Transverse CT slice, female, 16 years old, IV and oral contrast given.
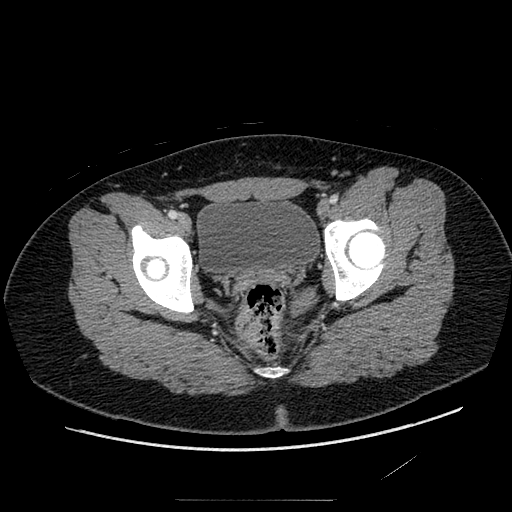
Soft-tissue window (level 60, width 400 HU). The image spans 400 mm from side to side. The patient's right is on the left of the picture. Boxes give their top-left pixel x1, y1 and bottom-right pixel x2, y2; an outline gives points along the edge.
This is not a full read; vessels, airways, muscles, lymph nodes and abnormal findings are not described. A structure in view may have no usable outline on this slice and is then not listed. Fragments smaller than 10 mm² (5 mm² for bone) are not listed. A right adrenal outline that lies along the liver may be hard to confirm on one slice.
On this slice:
- Right femoral head: outline [153, 260, 159, 260, 164, 265, 163, 273, 159, 277, 152, 277, 148, 273, 148, 264]
- Urinary bladder: outline [250, 201, 287, 202, 305, 212, 319, 236, 320, 247, 316, 257, 295, 266, 248, 267, 226, 272, 202, 268, 197, 225, 200, 210, 213, 203]
- Rectum: outline [259, 282, 269, 282, 276, 285, 284, 297, 281, 324, 284, 344, 280, 356, 272, 361, 263, 361, 258, 358, 244, 341, 238, 327, 238, 311, 242, 298, 249, 287]
- Left femoral head: outline [362, 232, 371, 232, 375, 234, 380, 238, 384, 246, 384, 253, 381, 260, 377, 264, 370, 267, 361, 267, 354, 263, 350, 257, 350, 242, 356, 235]
- Other bones: outline [137, 225, 141, 226, 152, 238, 178, 237, 189, 248, 192, 264, 190, 293, 193, 309, 191, 311, 177, 312, 156, 303, 139, 284, 133, 269, 134, 248, 131, 234] with a hole [145, 255, 162, 255, 169, 262, 172, 272, 161, 282, 154, 284, 148, 281, 139, 269, 139, 262]; outline [257, 366, 261, 368, 269, 368, 272, 366, 276, 368, 280, 367, 286, 368, 289, 371, 276, 377, 268, 377, 262, 376, 255, 372, 253, 369]; outline [361, 219, 372, 221, 377, 228, 365, 227, 353, 233, 345, 242, 343, 248, 344, 255, 353, 267, 362, 271, 373, 270, 379, 264, 382, 264, 383, 267, 377, 279, 369, 287, 355, 297, 339, 300, 336, 298, 335, 277, 326, 253, 324, 230, 336, 220, 358, 221]
- Skin surface: outline [251, 134, 309, 136, 412, 156, 450, 170, 477, 193, 511, 249, 509, 296, 497, 338, 483, 368, 462, 381, 375, 419, 325, 431, 287, 433, 279, 430, 255, 437, 207, 437, 153, 429, 88, 411, 39, 387, 20, 354, 4, 302, 4, 289, 12, 268, 37, 228, 73, 196, 111, 174, 203, 142]